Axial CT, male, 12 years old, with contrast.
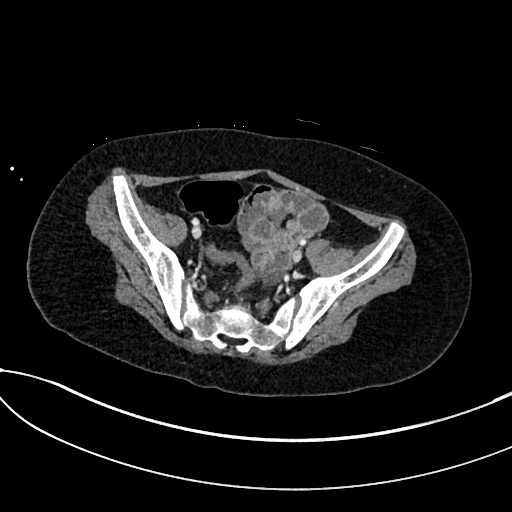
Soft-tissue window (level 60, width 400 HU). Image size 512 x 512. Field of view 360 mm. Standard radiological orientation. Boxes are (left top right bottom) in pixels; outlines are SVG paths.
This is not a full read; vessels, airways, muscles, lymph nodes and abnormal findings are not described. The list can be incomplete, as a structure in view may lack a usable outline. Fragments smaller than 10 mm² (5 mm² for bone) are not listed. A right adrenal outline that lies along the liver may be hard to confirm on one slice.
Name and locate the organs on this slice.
| Structure | Location |
|---|---|
| Small intestine | outline M259 183L314 198L325 206L329 215L321 230L309 238H301L291 248V265L288 268L274 269L263 274H259L253 265L251 254L243 247L238 230L242 205L253 186Z with a hole M288 213L294 216L286 221L285 228H281L280 224Z |
| Large intestine | outline M195 179H231L243 186L244 196L239 204L237 215L230 225L221 227L209 226L201 214L189 215L184 211L177 198L178 190L186 182Z; outline M212 241L214 242V246L217 249L237 250L244 256L255 274L256 282L252 286L237 292L234 289V285L243 277L237 264L233 261L226 266H216L208 260L205 253V246Z |
| Skeleton | outline M116 176L125 179L135 207L152 235L177 258L183 271L179 309L182 319L187 309L188 288L197 309L202 312L217 313L236 308L256 323L268 326L281 307L292 299L293 319L302 303L300 292L311 281L340 274L362 261L382 240L392 223L400 226L403 234L387 261L374 274L343 291L291 347L286 345L291 325L270 349L254 345L241 351L238 347L248 340L227 333L216 335L223 344L217 347L208 338L196 339L185 323L179 329L172 322L146 260L121 223L114 191Z |
| Outer skin contour | outline M194 128L236 129L336 144L366 154L432 192L456 220L465 240L471 270L467 311L459 331L444 353L425 370L393 385L340 395L254 397L198 387L173 377L137 369L79 343L50 325L32 298L26 266L32 231L59 181L81 157L112 140Z |